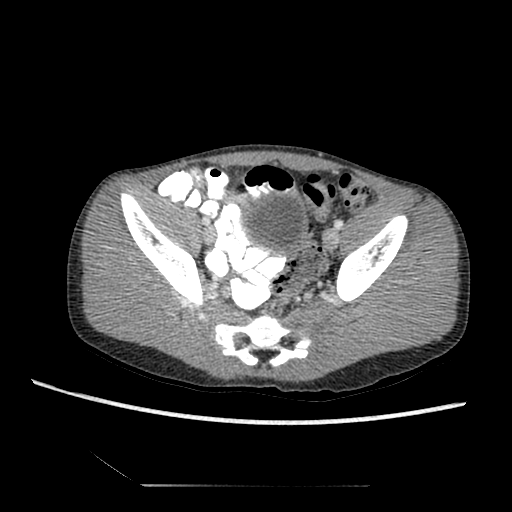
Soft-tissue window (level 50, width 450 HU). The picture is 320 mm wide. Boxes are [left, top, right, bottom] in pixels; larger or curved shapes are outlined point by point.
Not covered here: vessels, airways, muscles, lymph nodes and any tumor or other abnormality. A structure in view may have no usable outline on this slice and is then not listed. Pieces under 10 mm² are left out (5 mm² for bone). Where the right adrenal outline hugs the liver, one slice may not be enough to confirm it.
Transverse CT slice, boy aged 10.
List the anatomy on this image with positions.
Small intestine: outline 194,164 221,166 235,183 249,166 260,164 278,165 295,178 292,191 266,192 250,197 242,202 237,215 241,231 253,245 270,254 285,255 282,268 268,282 269,297 256,307 246,309 237,304 231,297 229,284 204,262 204,250 210,249 217,238 214,223 203,213 156,191 165,177
Large intestine: outline 342,171 364,182 370,189 371,196 363,207 354,211 344,211 341,198 338,196 335,199 327,219 324,222 316,221 311,238 325,247 331,261 329,269 301,290 278,317 263,313 261,307 276,297 270,288 272,279 284,268 289,256 305,242 306,204 301,193 301,182 311,172 317,172 327,181 334,182
Urinary bladder: outline 270,194 293,195 303,209 303,238 296,247 287,251 269,251 258,246 249,238 241,224 241,210 244,204
Bones: outline 123,193 131,195 151,222 193,258 202,288 203,299 201,301 193,304 177,292 140,249 132,237 124,217 121,205; outline 265,315 274,318 283,328 289,330 274,344 278,347 253,346 255,345 251,338 246,333 238,331 232,336 233,347 236,350 249,347 248,352 256,358 257,361 253,365 248,365 236,355 225,355 222,352 224,348 215,339 215,328 219,324 226,324 228,326 246,326 256,318; outline 304,338 310,341 306,348 307,354 305,357 289,358 285,362 277,366 273,365 270,362 270,360 280,353 281,348 293,350 296,347 296,345; outline 397,215 405,216 407,226 395,256 361,294 350,301 343,300 336,289 337,276 342,262
Skin surface: outline 243,144 275,144 318,150 412,182 438,196 456,218 469,258 469,308 465,328 456,344 433,361 362,389 303,393 258,388 210,388 173,381 121,363 85,343 70,320 66,272 76,222 96,187 120,170